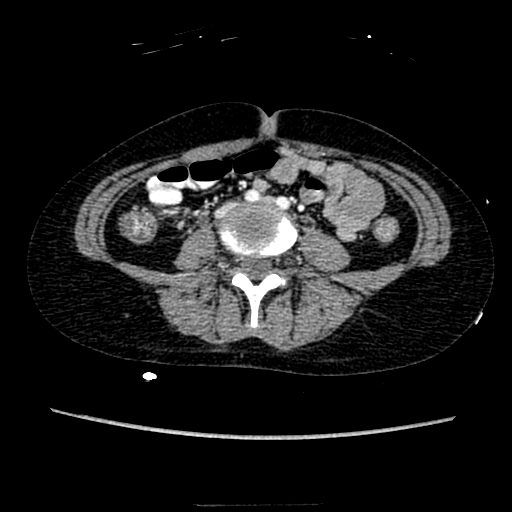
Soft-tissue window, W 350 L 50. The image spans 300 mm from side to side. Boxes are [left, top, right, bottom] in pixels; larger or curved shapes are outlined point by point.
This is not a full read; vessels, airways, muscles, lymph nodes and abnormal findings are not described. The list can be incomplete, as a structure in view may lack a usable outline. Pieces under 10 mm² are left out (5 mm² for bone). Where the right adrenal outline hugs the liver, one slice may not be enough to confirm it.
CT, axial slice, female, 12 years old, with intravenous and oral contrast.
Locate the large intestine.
Outline 130,205 146,206 151,209 157,216 156,231 153,237 145,243 130,243 116,231 115,223 118,212 121,208; outline 383,216 392,217 397,224 396,237 389,243 381,242 373,234 374,223.
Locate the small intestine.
Outline 264,144 286,148 315,160 345,162 365,171 383,186 385,202 382,211 365,229 359,230 354,239 340,238 335,226 322,213 323,201 306,205 300,200 300,187 307,176 305,170 300,171 291,184 279,183 263,174 231,175 202,190 183,188 180,190 181,201 164,208 155,206 148,198 146,182 162,169 227,157.
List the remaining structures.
Skeleton: [227, 235, 233, 243]; outline 237,274 243,274 255,286 260,284 267,276 271,274 277,275 282,280 282,282 279,285 269,289 262,296 257,309 257,324 255,326 251,324 252,310 246,293 240,287 232,282 232,279; outline 283,219 289,221 296,232 296,238 293,243 284,251 275,255 265,255 262,251 269,245 276,236 278,232 278,225
Outer skin contour: outline 217,102 245,102 272,111 314,108 344,114 388,132 444,172 477,207 493,249 495,269 491,291 475,323 446,349 420,363 391,371 344,377 316,377 240,366 192,367 129,361 85,347 55,329 36,306 26,274 30,237 48,201 77,172 137,132 186,110